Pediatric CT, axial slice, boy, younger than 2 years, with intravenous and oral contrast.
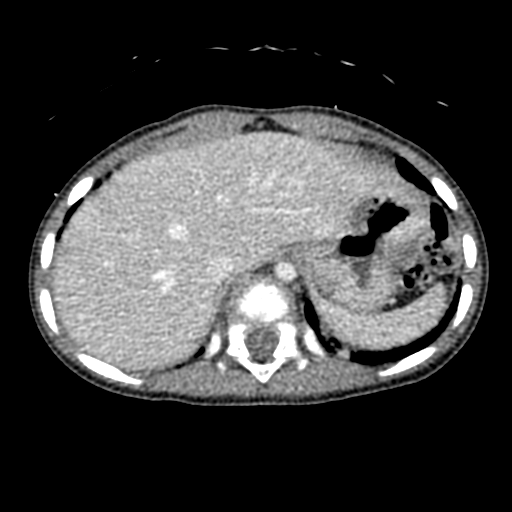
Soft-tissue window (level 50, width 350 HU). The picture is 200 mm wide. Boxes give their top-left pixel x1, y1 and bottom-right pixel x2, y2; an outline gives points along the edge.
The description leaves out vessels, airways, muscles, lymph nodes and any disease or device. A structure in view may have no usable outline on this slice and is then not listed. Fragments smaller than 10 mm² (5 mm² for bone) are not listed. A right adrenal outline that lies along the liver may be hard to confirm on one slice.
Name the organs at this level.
Spinal canal, left lung, esophagus, liver, spleen, stomach and large intestine.
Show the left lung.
At x1=306 y1=304 x2=316 y2=326; outline [452, 306, 453, 309, 451, 314, 441, 330, 431, 341, 417, 350, 396, 358, 384, 357, 378, 361, 363, 362, 356, 358, 356, 356, 359, 353, 382, 354, 412, 344, 437, 328]; x1=397 y1=159 x2=432 y2=192; about 2.2 cm² on this slice.
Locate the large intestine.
Outline [427, 197, 438, 201, 449, 215, 457, 238, 459, 259, 450, 270, 427, 285, 412, 290, 398, 289, 395, 285, 395, 277, 400, 258, 404, 251, 424, 233, 428, 225]; about 5.2 cm² on this slice.
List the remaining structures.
- Spinal canal: x1=245 y1=324 x2=279 y2=359
- Esophagus: x1=284 y1=245 x2=304 y2=262
- Liver: outline [254, 132, 289, 133, 370, 150, 386, 157, 410, 185, 377, 185, 360, 204, 355, 216, 335, 232, 317, 239, 286, 244, 236, 272, 215, 296, 213, 319, 201, 344, 190, 356, 173, 365, 150, 372, 127, 371, 79, 349, 66, 335, 58, 317, 52, 296, 51, 268, 58, 241, 80, 206, 109, 177, 135, 158, 196, 142]; about 72.8 cm² on this slice
- Spleen: outline [438, 283, 443, 284, 445, 288, 446, 301, 437, 321, 417, 337, 386, 348, 362, 347, 337, 337, 326, 326, 314, 303, 314, 298, 319, 296, 356, 310, 386, 312, 415, 302]; about 7.0 cm² on this slice
- Stomach: outline [384, 186, 406, 188, 420, 194, 427, 208, 427, 220, 420, 235, 405, 247, 397, 260, 388, 303, 376, 309, 361, 309, 334, 299, 314, 283, 304, 264, 305, 247, 330, 238, 348, 225, 356, 218, 370, 193]; about 14.0 cm² on this slice
- Skeleton: x1=40 y1=290 x2=57 y2=331; x1=41 y1=233 x2=54 y2=268; x1=68 y1=177 x2=92 y2=204; outline [80, 354, 84, 354, 100, 362, 112, 366, 123, 374, 140, 380, 140, 382, 137, 384, 129, 383, 100, 374, 85, 365, 78, 357]; x1=210 y1=335 x2=219 y2=353; outline [279, 323, 290, 324, 295, 329, 293, 337, 297, 354, 295, 356, 287, 356, 265, 381, 261, 381, 241, 363, 236, 356, 228, 353, 227, 350, 230, 345, 229, 331, 233, 325, 243, 324, 245, 326, 242, 332, 244, 335, 243, 342, 249, 354, 247, 359, 253, 364, 264, 365, 270, 364, 276, 359, 273, 353, 279, 343]; x1=240 y1=284 x2=287 y2=321; x1=305 y1=330 x2=321 y2=353; outline [429, 347, 434, 348, 433, 352, 419, 363, 395, 373, 387, 375, 380, 374, 381, 372, 395, 366, 403, 359]; x1=432 y1=178 x2=457 y2=209; x1=454 y1=284 x2=472 y2=325; x1=463 y1=234 x2=476 y2=267
- Outer skin contour: outline [209, 104, 338, 108, 389, 128, 444, 169, 477, 217, 488, 259, 487, 290, 481, 313, 466, 341, 446, 363, 413, 383, 338, 401, 295, 406, 205, 406, 139, 399, 107, 391, 74, 373, 55, 355, 38, 329, 28, 291, 32, 245, 50, 205, 69, 179, 115, 140, 182, 110]